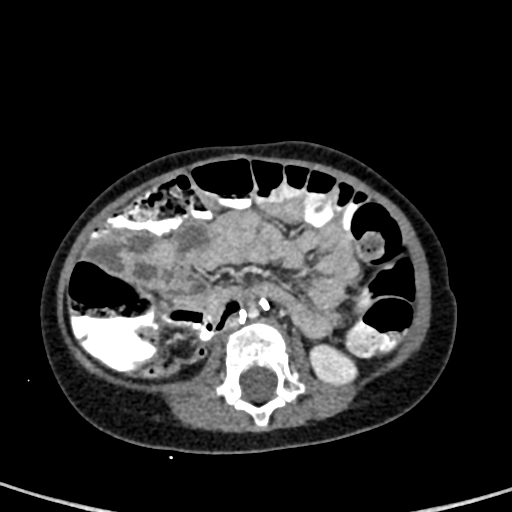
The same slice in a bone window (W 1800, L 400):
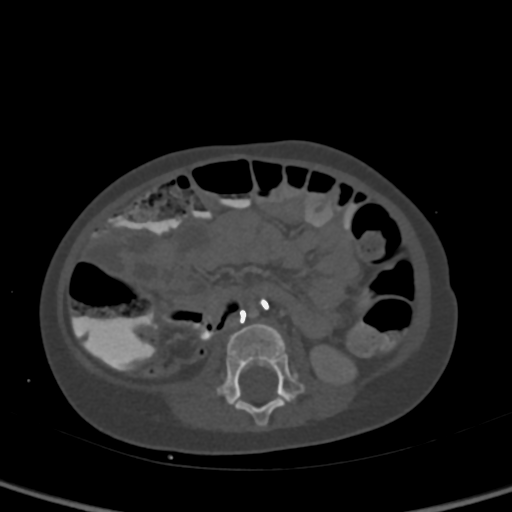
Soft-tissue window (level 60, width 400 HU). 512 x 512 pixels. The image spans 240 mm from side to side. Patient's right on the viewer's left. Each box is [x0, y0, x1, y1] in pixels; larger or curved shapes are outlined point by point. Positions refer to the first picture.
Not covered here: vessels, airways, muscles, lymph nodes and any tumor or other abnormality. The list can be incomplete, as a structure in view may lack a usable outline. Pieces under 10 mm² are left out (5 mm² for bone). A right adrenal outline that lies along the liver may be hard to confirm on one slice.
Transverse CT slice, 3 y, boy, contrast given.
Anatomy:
[{"structure": "large intestine", "location": ["outline 81,258 97,261 154,295 162,343 171,353 170,361 175,357 190,358 200,344 205,346 207,354 169,375 138,379 125,376 86,353 73,337 66,299 69,272 75,261", "outline 229,157 265,158 327,172 365,191 393,213 411,252 417,288 413,325 393,350 376,359 364,359 347,349 345,333 356,319 352,311 366,279 377,267 360,259 352,237 340,225 339,213 319,228 304,223 303,204 299,197 280,203 256,203 244,210 225,209 207,221 190,219 162,238 138,230 88,238 100,221 147,188 190,168"]},
{"structure": "small intestine", "location": ["outline 297,198 301,203 300,220 305,226 320,230 339,216 339,228 351,239 363,271 360,283 346,289 348,297 337,308 345,324 321,339 300,333 282,304 259,297 239,310 225,330 202,342 183,329 161,323 159,301 150,289 95,258 81,255 89,242 121,232 135,231 166,239 192,220 208,223 226,211 243,212 258,204 284,204"]},
{"structure": "spinal canal", "location": ["[242, 366, 276, 401]"]},
{"structure": "left kidney", "location": ["[309, 343, 358, 387]"]},
{"structure": "bones", "location": ["outline 255,323 271,326 280,334 285,345 289,373 304,387 304,390 293,399 274,408 265,425 258,425 250,413 228,403 225,396 218,394 216,390 224,383 227,374 226,350 229,337 with a hole 253,360 267,361 278,377 276,390 278,396 259,408 239,398 241,394 239,374"]},
{"structure": "skin surface", "location": ["outline 283,141 320,144 359,160 410,201 434,231 445,256 456,307 455,336 439,377 413,407 395,419 362,433 300,447 235,455 198,455 141,447 98,429 73,407 62,391 48,361 42,338 40,304 43,286 64,236 107,187 152,160 185,150 237,148"]}]